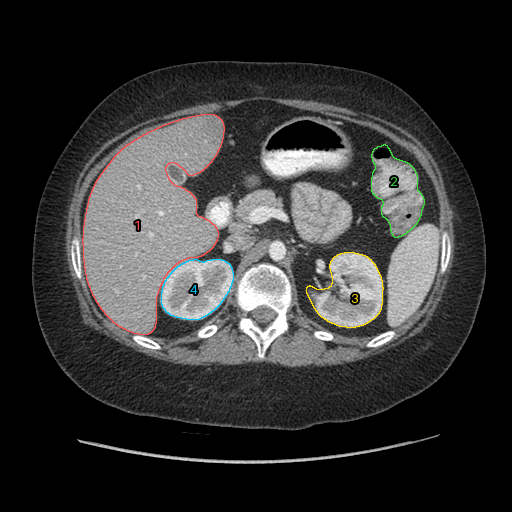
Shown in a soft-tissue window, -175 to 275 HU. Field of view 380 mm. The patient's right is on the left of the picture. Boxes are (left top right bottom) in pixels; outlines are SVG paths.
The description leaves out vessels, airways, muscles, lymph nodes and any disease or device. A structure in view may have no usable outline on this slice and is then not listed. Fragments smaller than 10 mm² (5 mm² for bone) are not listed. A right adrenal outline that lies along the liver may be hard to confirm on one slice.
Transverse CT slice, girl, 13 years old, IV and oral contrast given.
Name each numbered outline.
1: liver
2: large bowel
3: left kidney
4: right kidney
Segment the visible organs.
[{"structure": "vertebral canal", "location": ["(252 306 275 323)"]},
{"structure": "liver", "location": ["outline M201 114H214L223 122V138L216 155L202 171L193 175H188L173 162L165 170L175 185L195 197L196 213L215 225L218 237L209 251L180 261L167 273L156 297L154 329L148 334L133 333L118 326L104 313L88 285L82 243L88 199L100 174L124 146L162 125Z"]},
{"structure": "gallbladder", "location": ["(168 165 185 184)"]},
{"structure": "spleen", "location": ["outline M425 223L433 224L438 231V261L435 274L417 309L402 324L392 327L387 322V274L390 257L401 240L416 227Z"]},
{"structure": "stomach", "location": ["(248 176 259 187)", "outline M299 118L325 121L343 134L349 146V156L341 167L310 169L285 178L275 177L264 169L262 153L269 135L281 126Z"]},
{"structure": "pancreas", "location": ["outline M262 188H268L279 193L283 199V206L281 208H278L265 203H260L250 210L244 221L238 219L236 216V207L239 201L250 192Z"]},
{"structure": "duodenum", "location": ["(206 196 232 226)"]},
{"structure": "small bowel", "location": ["outline M300 181L309 182L320 188L336 192L350 203L352 220L348 229L340 237L327 243H311L299 235L292 219L290 194L293 184Z"]},
{"structure": "large bowel", "location": ["outline M383 144L387 145L395 158L409 163L414 168L417 175V189L424 199L417 223L405 234L398 237L392 235L388 221L381 214L382 200L371 191V177L375 168L371 154L374 148Z"]},
{"structure": "right kidney", "location": ["outline M193 259L203 262L221 259L229 263L233 272L229 291L214 310L199 319H186L170 315L161 304L164 281L177 266Z"]},
{"structure": "left kidney", "location": ["outline M344 252L367 256L375 264L382 280V304L379 313L367 323L355 327L339 326L321 317L306 293V287L309 285L317 289L331 285L330 261L337 254Z"]},
{"structure": "bone", "location": ["(72 239 80 277)", "outline M135 336L148 338L155 342L159 347L151 348L143 346L134 339Z", "(198 325 216 337)", "outline M261 264L273 266L280 270L290 287V299L285 312L287 328L269 343L262 357L258 355L257 344L240 327V322L243 318L249 319L264 332L274 322L278 313L266 304L246 310L238 302V288L242 278L250 269L257 268Z", "(315 331 332 339)", "outline M386 332H393L392 336L387 341L377 346L368 345L374 338Z", "(442 234 451 270)"]},
{"structure": "body surface (skin)", "location": ["outline M219 60L236 63L305 62L373 74L409 95L457 154L473 187L481 215L485 241L483 289L473 324L459 352L445 372L416 395L375 415L304 429L212 427L134 415L108 405L79 387L52 355L40 328L34 303L32 253L38 207L56 162L89 114L123 84L161 68Z"]}]